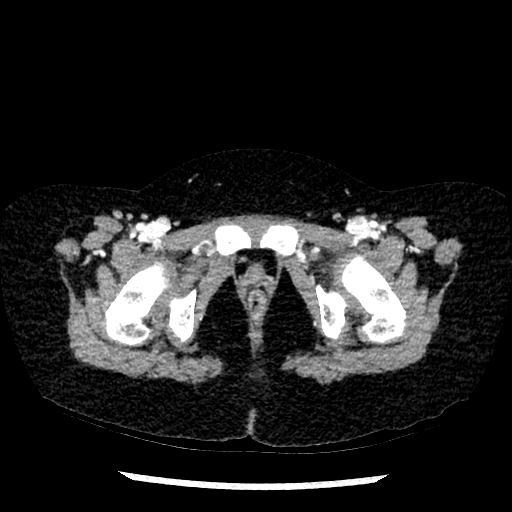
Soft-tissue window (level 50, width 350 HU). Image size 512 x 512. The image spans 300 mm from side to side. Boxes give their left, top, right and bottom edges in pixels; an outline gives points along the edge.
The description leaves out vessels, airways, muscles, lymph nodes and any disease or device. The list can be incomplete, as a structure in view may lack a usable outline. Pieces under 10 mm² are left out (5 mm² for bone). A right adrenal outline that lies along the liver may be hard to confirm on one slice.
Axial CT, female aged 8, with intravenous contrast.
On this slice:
Urinary bladder at left=245, top=261, right=265, bottom=277. The rectum is at left=247, top=288, right=267, bottom=316; 1.7 cm². The right proximal femur is at outline (156, 263) (164, 267) (166, 280) (161, 292) (142, 319) (143, 324) (150, 331) (149, 334) (142, 341) (133, 344) (114, 339) (106, 329) (107, 309) (134, 275); 10.0 cm². Left proximal femur at outline (356, 255) (365, 258) (383, 276) (405, 308) (406, 318) (403, 330) (400, 335) (393, 339) (382, 342) (373, 341) (363, 330) (363, 325) (373, 315) (363, 309) (358, 300) (346, 289) (341, 279) (345, 267); 10.9 cm². The other bones are at left=169, top=290, right=196, bottom=341; left=215, top=225, right=250, bottom=255; left=260, top=225, right=298, bottom=255; left=315, top=286, right=346, bottom=338. The skin surface is at outline (240, 148) (269, 148) (305, 154) (386, 190) (463, 181) (486, 186) (501, 196) (510, 213) (510, 297) (487, 363) (466, 397) (437, 417) (406, 429) (383, 431) (333, 445) (279, 448) (246, 439) (207, 443) (146, 435) (69, 411) (39, 390) (19, 351) (1, 298) (1, 215) (8, 206) (32, 190) (53, 184) (138, 188) (194, 158).